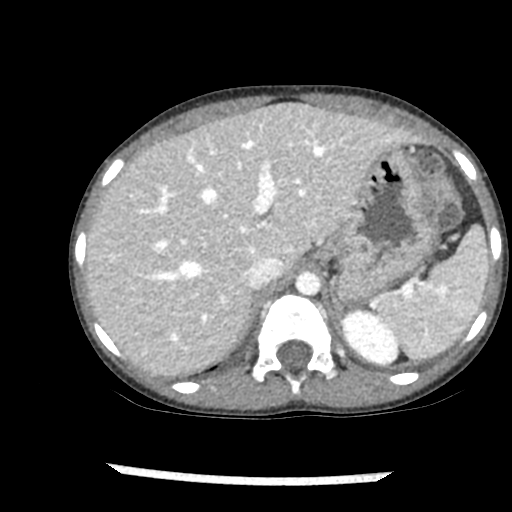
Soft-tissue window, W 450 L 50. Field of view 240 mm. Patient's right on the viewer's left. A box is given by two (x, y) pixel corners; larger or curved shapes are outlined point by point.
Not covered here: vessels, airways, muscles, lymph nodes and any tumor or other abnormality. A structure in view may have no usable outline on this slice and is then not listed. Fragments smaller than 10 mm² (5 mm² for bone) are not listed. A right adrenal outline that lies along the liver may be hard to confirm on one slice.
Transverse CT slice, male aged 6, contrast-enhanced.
Anatomy:
[{"structure": "liver", "location": ["outline (282, 102) (308, 104) (386, 122) (416, 132) (431, 143) (400, 143) (385, 148) (370, 165) (341, 227) (293, 264) (287, 266) (279, 258) (265, 256) (247, 266) (244, 275) (253, 292) (251, 307) (236, 343) (224, 357) (184, 375) (158, 375) (143, 371) (130, 362) (110, 339) (96, 318) (88, 295) (85, 248) (106, 189) (137, 153) (160, 140) (226, 116)"]},
{"structure": "spinal canal", "location": ["(276, 340)-(313, 372)"]},
{"structure": "stomach", "location": ["outline (396, 146) (403, 149) (411, 164) (419, 193) (437, 226) (437, 242) (422, 261) (398, 281) (362, 303) (348, 304) (334, 287) (338, 261) (331, 241) (344, 228) (374, 162) (384, 151)"]},
{"structure": "left adrenal gland", "location": ["(331, 293)-(351, 319)"]},
{"structure": "left kidney", "location": ["(340, 310)-(398, 365)"]},
{"structure": "spleen", "location": ["outline (475, 223) (483, 229) (488, 254) (487, 277) (477, 310) (467, 328) (450, 346) (431, 357) (413, 359) (405, 353) (394, 331) (376, 311) (378, 303) (396, 292) (409, 297) (437, 265) (456, 252)"]},
{"structure": "large intestine", "location": ["outline (424, 149) (433, 150) (441, 156) (445, 162) (446, 176) (455, 184) (462, 195) (463, 219) (448, 230) (440, 229) (420, 191) (413, 160)"]},
{"structure": "skeleton", "location": ["(75, 233)-(86, 264)", "outline (95, 324) (101, 327) (118, 350) (120, 354) (119, 355) (109, 350) (102, 343) (95, 331)", "(102, 159)-(123, 185)", "(172, 382)-(199, 393)", "outline (285, 295) (306, 298) (323, 319) (330, 335) (329, 353) (333, 363) (331, 368) (334, 372) (333, 376) (328, 378) (325, 373) (317, 369) (308, 369) (307, 365) (312, 357) (313, 348) (306, 341) (293, 338) (277, 346) (275, 353) (281, 367) (277, 370) (268, 370) (261, 381) (254, 377) (253, 369) (260, 353) (258, 336) (265, 315) (269, 307)", "(288, 377)-(299, 393)", "(339, 350)-(343, 355)", "(390, 373)-(418, 384)", "(454, 151)-(476, 179)", "(465, 312)-(486, 340)", "(490, 228)-(501, 259)"]},
{"structure": "outer skin contour", "location": ["outline (282, 84) (367, 88) (395, 96) (422, 110) (460, 138) (479, 160) (510, 233) (510, 286) (482, 348) (444, 385) (390, 411) (350, 417) (298, 411) (252, 419) (191, 414) (154, 401) (118, 378) (95, 351) (76, 311) (68, 269) (70, 236) (84, 192) (104, 160) (140, 127) (181, 102) (227, 88)"]}]